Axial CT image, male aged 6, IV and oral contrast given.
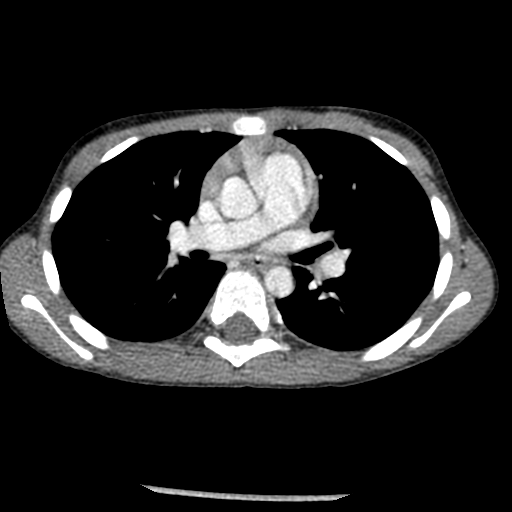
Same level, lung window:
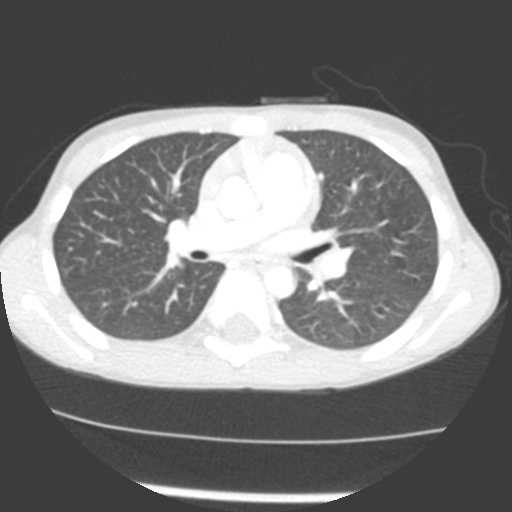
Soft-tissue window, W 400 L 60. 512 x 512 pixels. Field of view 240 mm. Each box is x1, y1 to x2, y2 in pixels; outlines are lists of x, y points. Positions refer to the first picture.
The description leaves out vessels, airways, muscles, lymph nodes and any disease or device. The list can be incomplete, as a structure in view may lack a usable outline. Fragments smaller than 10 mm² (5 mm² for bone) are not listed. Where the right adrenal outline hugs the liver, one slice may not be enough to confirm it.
On this slice:
Right lung: outline [185, 131, 201, 134, 223, 132, 237, 136, 238, 141, 224, 151, 203, 176, 195, 211, 186, 221, 175, 219, 169, 224, 165, 235, 169, 247, 166, 266, 178, 265, 180, 258, 201, 250, 209, 260, 221, 262, 225, 269, 199, 316, 182, 332, 154, 341, 119, 339, 89, 322, 66, 294, 54, 258, 52, 234, 76, 187, 96, 168, 142, 140]. The thymus is at outline [256, 135, 274, 136, 293, 145, 303, 155, 305, 164, 282, 149, 262, 148, 249, 151, 239, 155, 235, 159, 235, 168, 221, 179, 215, 193, 211, 197, 202, 196, 202, 182, 207, 171, 214, 162, 242, 138]. Spinal canal at x1=223 y1=313 x2=256 y2=347. Esophagus at x1=244 y1=252 x2=271 y2=273. The left lung is at outline [315, 129, 359, 136, 404, 166, 424, 191, 437, 228, 438, 263, 429, 291, 397, 329, 383, 339, 358, 349, 331, 349, 300, 337, 286, 325, 277, 305, 296, 286, 293, 269, 300, 264, 291, 257, 334, 238, 331, 230, 314, 231, 311, 227, 319, 208, 321, 176, 295, 144, 278, 134, 280, 130] with a hole [335, 244, 350, 249, 346, 270, 341, 276, 310, 290, 307, 285, 312, 277, 304, 266]. Bones: outline [27, 294, 34, 296, 40, 302, 56, 326, 71, 341, 91, 353, 92, 356, 90, 359, 85, 359, 82, 357, 60, 336, 54, 327, 42, 314, 34, 309, 27, 308, 22, 304, 21, 299]; x1=42 y1=251 x2=59 y2=293; x1=50 y1=187 x2=70 y2=221; outline [71, 315, 77, 316, 101, 333, 105, 338, 107, 347, 97, 347, 84, 339, 74, 329, 69, 317]; outline [131, 137, 135, 137, 137, 139, 116, 155, 107, 160, 101, 160, 107, 151]; outline [209, 336, 216, 337, 222, 343, 228, 346, 251, 345, 257, 339, 268, 338, 286, 349, 280, 348, 264, 352, 251, 357, 239, 366, 235, 366, 229, 360, 222, 357, 205, 345, 204, 340]; x1=210 y1=271 x2=269 y2=331; x1=233 y1=117 x2=265 y2=134; x1=277 y1=314 x2=281 y2=322; outline [416, 318, 421, 319, 418, 327, 413, 334, 396, 350, 382, 358, 375, 360, 365, 360, 363, 358, 371, 348]; outline [371, 137, 377, 138, 396, 149, 406, 159, 407, 163, 401, 163, 392, 157, 377, 145, 371, 139]; outline [463, 291, 466, 291, 470, 294, 469, 301, 450, 312, 438, 324, 423, 343, 417, 347, 411, 347, 411, 342, 423, 335, 442, 315, 452, 300]; x1=431 y1=196 x2=450 y2=238; outline [448, 252, 452, 257, 452, 267, 449, 279, 442, 293, 435, 298, 434, 282, 436, 274, 442, 258]. The skin surface is at outline [280, 105, 370, 110, 407, 124, 426, 140, 461, 211, 489, 253, 497, 275, 495, 303, 486, 318, 468, 336, 422, 363, 370, 381, 336, 387, 268, 389, 172, 387, 121, 381, 56, 363, 35, 351, 16, 334, 1, 303, 1, 238, 35, 210, 60, 161, 79, 138, 102, 124, 135, 114].